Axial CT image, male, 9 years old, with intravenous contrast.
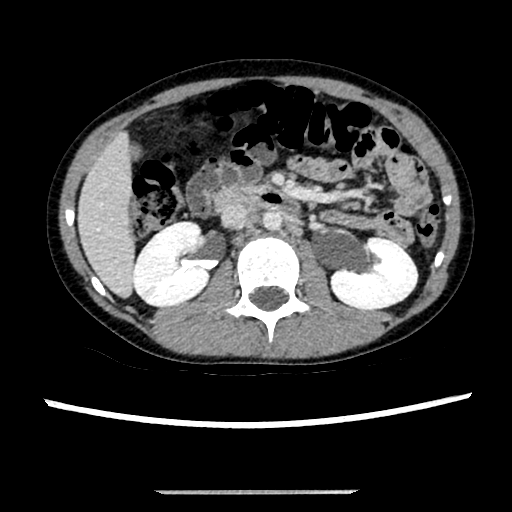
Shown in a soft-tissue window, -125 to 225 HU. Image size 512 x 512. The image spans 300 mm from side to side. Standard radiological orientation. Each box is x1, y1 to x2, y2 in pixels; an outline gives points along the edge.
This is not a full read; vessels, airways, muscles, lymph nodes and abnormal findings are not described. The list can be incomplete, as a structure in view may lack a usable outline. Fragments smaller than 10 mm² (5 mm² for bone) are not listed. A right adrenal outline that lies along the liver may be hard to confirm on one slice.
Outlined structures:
Vertebral canal: x1=252 y1=285 x2=285 y2=311. Liver: outline [122, 130, 127, 132, 127, 220, 134, 254, 131, 293, 127, 298, 113, 292, 93, 269, 82, 247, 77, 223, 78, 200, 84, 181, 94, 163]. Gallbladder: x1=129 y1=141 x2=142 y2=162. The duodenum is at x1=215 y1=184 x2=300 y2=211. Small bowel: outline [251, 123, 273, 139, 277, 156, 275, 160, 263, 167, 263, 176, 257, 183, 231, 185, 213, 190, 210, 194, 209, 217, 204, 219, 193, 217, 186, 203, 187, 181, 211, 154, 218, 154, 227, 149, 237, 130]; x1=217 y1=116 x2=235 y2=132; outline [380, 125, 395, 129, 424, 162, 429, 173, 432, 200, 416, 215, 402, 216, 411, 223, 415, 238, 407, 248, 391, 238, 376, 235, 370, 229, 330, 225, 318, 218, 319, 212, 326, 208, 372, 219, 390, 210, 398, 192, 386, 175, 382, 156, 376, 158, 367, 171, 361, 169, 353, 178, 337, 182, 312, 179, 285, 165, 288, 156, 299, 153, 311, 157, 341, 157, 351, 166, 351, 151, 363, 131]. The large bowel is at outline [165, 152, 171, 152, 175, 158, 175, 170, 184, 196, 183, 206, 169, 223, 155, 231, 150, 231, 140, 240, 133, 241, 129, 224, 129, 195, 132, 177, 143, 160, 158, 158]; x1=186 y1=138 x2=202 y2=157; outline [253, 79, 301, 84, 312, 89, 318, 98, 337, 104, 358, 100, 370, 107, 373, 116, 348, 152, 306, 145, 288, 151, 256, 123, 255, 118, 262, 112, 260, 108, 228, 115, 215, 115, 206, 108, 206, 100, 212, 92, 231, 89]; x1=414 y1=203 x2=441 y2=249. The right kidney is at outline [181, 221, 197, 224, 200, 236, 197, 245, 182, 255, 178, 263, 185, 268, 202, 268, 209, 278, 206, 285, 189, 299, 163, 307, 150, 305, 138, 295, 134, 287, 133, 269, 136, 259, 154, 235, 165, 227]. Left kidney: outline [369, 237, 387, 238, 399, 245, 413, 260, 418, 273, 415, 287, 404, 299, 378, 309, 360, 309, 348, 305, 334, 294, 330, 286, 330, 279, 335, 271, 346, 269, 356, 274, 364, 274, 378, 262, 368, 247]. Bone at x1=66 y1=210 x2=73 y2=225; x1=92 y1=277 x2=105 y2=294; outline [260, 238, 275, 238, 291, 247, 298, 263, 294, 295, 308, 307, 306, 310, 294, 311, 280, 317, 275, 323, 271, 340, 267, 326, 259, 318, 243, 314, 236, 316, 227, 311, 236, 305, 242, 296, 238, 275, 240, 253, 250, 242] with a hole [261, 285, 278, 285, 289, 293, 290, 298, 276, 310, 261, 310, 248, 299, 248, 294]; x1=434 y1=252 x2=443 y2=265; x1=444 y1=196 x2=451 y2=204. The body surface (skin) is at outline [243, 58, 318, 62, 374, 80, 415, 104, 454, 150, 467, 178, 473, 203, 474, 234, 469, 262, 449, 301, 407, 337, 371, 353, 325, 365, 208, 366, 176, 363, 147, 353, 112, 332, 87, 312, 62, 282, 48, 246, 46, 208, 56, 169, 75, 138, 109, 107, 161, 78, 211, 62].